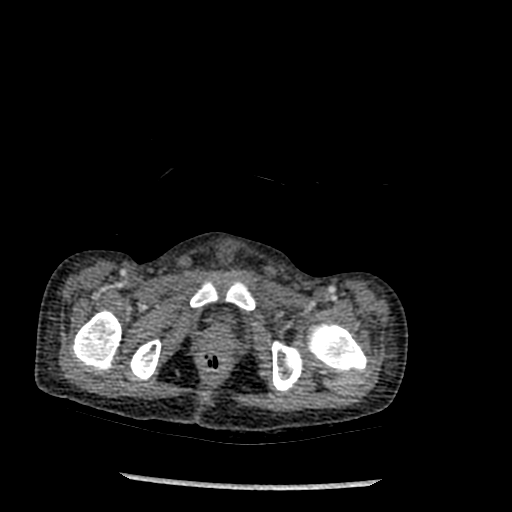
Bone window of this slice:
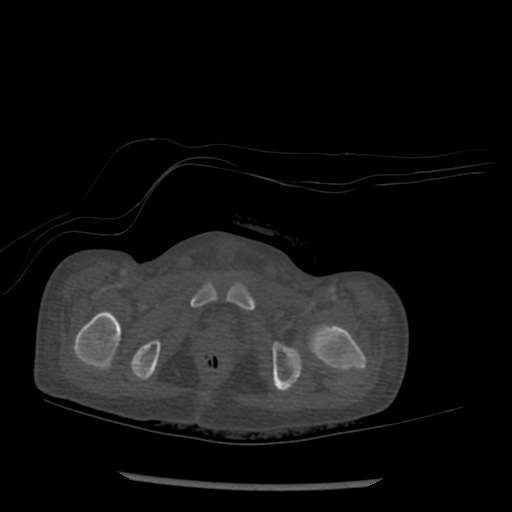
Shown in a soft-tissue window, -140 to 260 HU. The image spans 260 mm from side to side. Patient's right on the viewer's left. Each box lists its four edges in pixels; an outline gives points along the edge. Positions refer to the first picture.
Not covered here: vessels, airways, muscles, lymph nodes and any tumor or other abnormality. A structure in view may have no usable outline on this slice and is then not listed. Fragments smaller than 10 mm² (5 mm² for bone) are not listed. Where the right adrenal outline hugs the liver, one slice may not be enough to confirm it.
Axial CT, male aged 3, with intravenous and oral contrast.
Structures:
[{"structure": "bladder", "location": ["left=201, top=305, right=241, bottom=343"]},
{"structure": "rectum", "location": ["left=196, top=344, right=233, bottom=379"]},
{"structure": "upper right femur", "location": ["left=74, top=311, right=121, bottom=369"]},
{"structure": "upper left femur", "location": ["left=309, top=324, right=365, bottom=369"]},
{"structure": "remaining bones", "location": ["left=130, top=340, right=160, bottom=379", "outline (207, 283) (211, 284) (214, 288) (217, 298) (215, 300) (208, 301) (202, 305) (193, 307) (190, 304) (191, 299)", "left=226, top=283, right=254, bottom=310", "left=271, top=342, right=301, bottom=390"]},
{"structure": "body surface (skin)", "location": ["outline (211, 232) (264, 242) (311, 274) (363, 272) (384, 281) (401, 303) (408, 332) (405, 369) (391, 401) (371, 415) (342, 425) (280, 436) (230, 437) (192, 427) (113, 415) (61, 399) (41, 388) (34, 368) (39, 310) (46, 285) (63, 261) (88, 250) (112, 250) (148, 260) (184, 240)"]}]